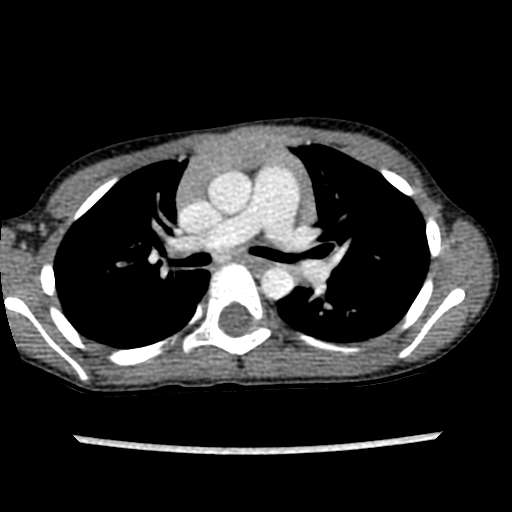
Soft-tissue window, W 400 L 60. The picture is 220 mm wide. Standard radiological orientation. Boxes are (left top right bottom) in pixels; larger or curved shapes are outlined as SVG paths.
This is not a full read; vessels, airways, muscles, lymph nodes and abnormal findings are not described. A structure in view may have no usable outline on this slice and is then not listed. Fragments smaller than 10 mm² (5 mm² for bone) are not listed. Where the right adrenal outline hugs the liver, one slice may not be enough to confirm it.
Axial CT image, 4 y, girl, with intravenous and oral contrast.
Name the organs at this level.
Spinal canal, right lung, left lung, thymus and esophagus.
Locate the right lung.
Outline M164 162H174L182 167L173 196L174 214L169 218L159 211L156 217L151 218L150 226L155 237L144 260L161 280L178 272H206L205 290L187 321L155 341L137 346L99 341L77 329L65 312L54 270L58 251L75 223L112 188L139 170Z.
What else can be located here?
Spinal canal: outline M231 302H239L243 304L249 310L251 315V323L247 332L240 336L227 335L218 327V316L220 311Z
Left lung: outline M314 146L335 150L379 174L413 203L425 228L428 262L416 295L391 326L361 339L332 340L312 335L286 321L278 309L282 300L301 290L309 291L328 310L331 307L326 299L328 282L351 242L348 238L341 243L328 238L321 224L312 178L304 161L307 151Z
Thymus: outline M257 142L279 144L301 162L311 183V207L304 208L302 186L291 171L280 165L261 163L219 173L207 184L200 199L183 209L178 208V187L189 161L194 156Z
Esophagus: (235 255 274 278)
Bones: outline M7 297H16L26 305L34 318L51 340L81 368L86 376L85 379H82L76 369L47 342L28 317L19 312L8 309L5 303V299Z; (40 265 54 295); (51 308 83 347); outline M113 179H115V181L111 186L88 209L75 218V214L82 204L99 187Z; outline M159 342H163L159 347V353L144 361L134 364L123 365L116 363L111 359V356L113 354L121 350L141 348Z; outline M232 266L244 270L253 281L262 313L259 318H256L246 306L234 300L221 309L217 326L224 334L232 338L250 334L260 328L269 330V335L241 354L231 353L213 344H200L185 351V339L206 320L209 301L212 297L211 289L214 276Z; (193 307 201 320); outline M302 336L312 338L324 344H328L338 348H350L356 350L345 352L339 349L335 350L322 348L309 343L303 339Z; (382 170 413 194); outline M457 288L463 290V299L459 303L447 309L431 325L416 346L407 355L401 357L400 353L413 342L424 325L447 296Z; outline M429 280L432 285V291L427 303L416 320L407 327H404L403 326L406 322V316L408 311L425 283Z; (426 219 440 255)
Skin surface: outline M282 117L345 119L389 134L420 160L445 193L487 233L498 262L495 293L483 316L454 348L418 369L368 382L169 387L115 395L86 391L35 367L22 355L1 305L2 222L30 206L63 168L99 148L145 136Z